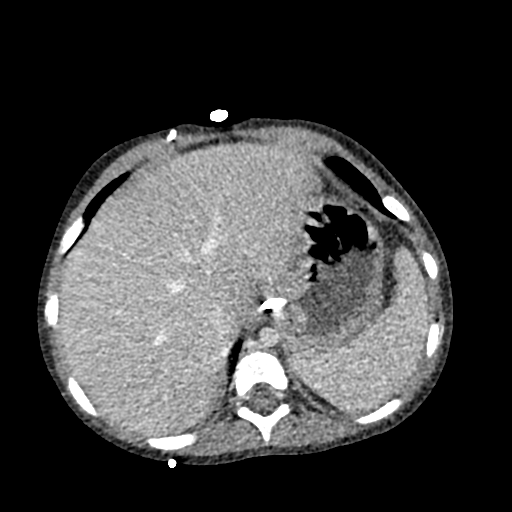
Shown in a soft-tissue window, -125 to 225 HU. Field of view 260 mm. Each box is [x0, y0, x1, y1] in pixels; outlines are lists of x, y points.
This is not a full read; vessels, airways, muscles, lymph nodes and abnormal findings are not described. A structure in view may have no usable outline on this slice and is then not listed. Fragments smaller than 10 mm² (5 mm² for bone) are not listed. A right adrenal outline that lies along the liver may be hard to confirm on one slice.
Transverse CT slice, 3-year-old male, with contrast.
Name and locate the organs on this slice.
The spinal canal is at outline 259,383 267,384 270,386 279,398 277,405 267,413 258,413 254,411 247,403 247,397 250,389 255,384. Right lung at outline 121,177 124,177 124,179 105,198 89,220 87,220 85,216 86,210 92,200 103,188. The left lung is at outline 330,159 341,159 349,163 360,173 374,188 384,210 378,208 373,204 361,192 355,189 348,181 338,173 330,164. The esophagus is at outline 268,291 271,291 270,300 272,304 272,315 274,324 270,327 259,327 250,331 246,330 242,326 242,318 249,301 254,296. Liver: outline 246,141 296,146 309,159 319,177 317,188 297,215 296,249 291,264 274,287 248,300 229,348 225,387 211,415 197,427 179,433 144,436 125,431 96,410 64,357 58,309 68,258 105,201 149,163 182,150. Spleen: outline 400,245 411,252 428,289 429,321 421,363 411,382 393,399 363,413 344,411 300,379 290,365 290,357 341,346 361,335 390,307 395,293 394,255. The stomach is at outline 318,196 337,198 352,205 380,231 384,242 381,310 357,336 339,345 319,351 289,352 282,346 271,298 294,262 299,244 300,212 309,200. Skeleton: [46, 295, 58, 324]; [61, 218, 81, 252]; [69, 378, 95, 414]; outline 186,434 192,435 193,440 186,445 173,449 155,447 151,445 148,441 152,438 173,436 174,437; outline 255,352 269,354 277,360 287,381 284,388 276,388 266,381 257,381 243,395 238,394 235,382 235,374 238,370 237,366 244,357; outline 282,404 287,405 288,412 278,419 270,428 269,438 267,440 264,438 260,429 253,422 241,417 238,414 238,410 242,407 245,407 251,412 265,417 271,415; [358, 400, 399, 423]; [383, 196, 409, 220]; [423, 253, 437, 278]; [427, 324, 438, 355]. The outer skin contour is at outline 215,116 235,119 297,118 334,128 370,152 405,189 429,222 449,273 453,305 451,341 445,365 431,392 412,414 391,429 314,453 262,456 212,465 171,464 135,455 100,437 75,415 56,387 40,348 37,300 48,247 72,191 87,169 114,146 147,132.